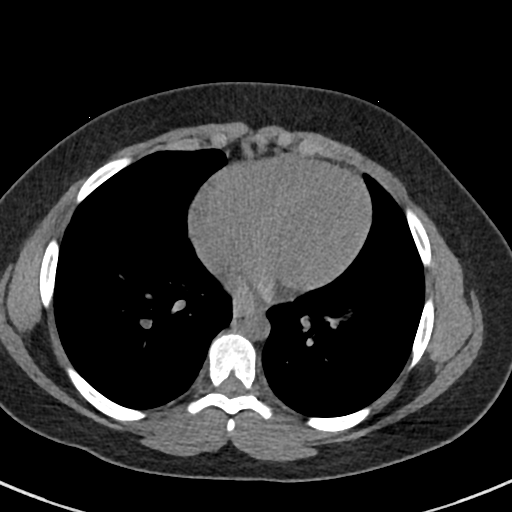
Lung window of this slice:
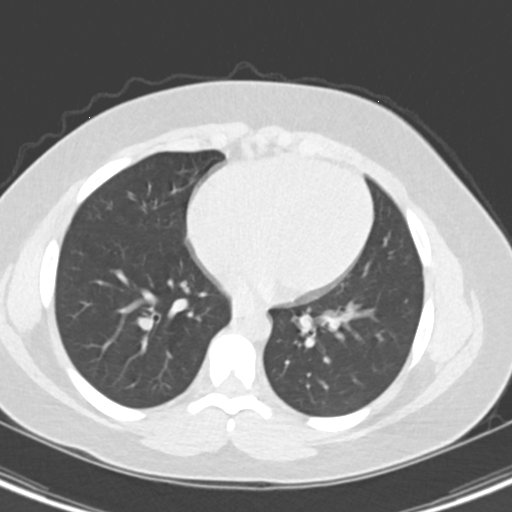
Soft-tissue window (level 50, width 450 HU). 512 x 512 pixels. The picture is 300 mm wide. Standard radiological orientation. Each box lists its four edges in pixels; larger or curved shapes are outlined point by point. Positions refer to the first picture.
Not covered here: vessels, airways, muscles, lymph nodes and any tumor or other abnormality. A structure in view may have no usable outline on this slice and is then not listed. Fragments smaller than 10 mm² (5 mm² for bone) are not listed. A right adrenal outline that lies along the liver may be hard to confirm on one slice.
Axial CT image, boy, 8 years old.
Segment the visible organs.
[{"structure": "vertebral canal", "location": ["left=218, top=377, right=245, bottom=396"]},
{"structure": "right lung", "location": ["outline (211, 148) (221, 151) (226, 161) (193, 192) (187, 206) (187, 239) (201, 265) (231, 299) (231, 318) (209, 342) (195, 378) (182, 393) (145, 409) (121, 405) (101, 393) (77, 371) (60, 340) (54, 314) (54, 289) (64, 233) (76, 209) (99, 186) (131, 164) (155, 152) (195, 152) with a hole (145, 291) (154, 299) (146, 300) (143, 297) with a hole (177, 299) (184, 299) (186, 307) (170, 315) (171, 306) with a hole (141, 317) (153, 320) (148, 330) (137, 322)"]},
{"structure": "left lung", "location": ["outline (366, 177) (372, 178) (399, 207) (419, 255) (423, 267) (423, 306) (419, 322) (411, 350) (399, 374) (378, 397) (344, 415) (305, 415) (287, 405) (272, 390) (266, 378) (262, 351) (272, 329) (267, 312) (273, 306) (293, 302) (331, 284) (358, 257) (374, 217) with a hole (349, 305) (354, 314) (335, 330) (321, 322) (326, 313) (340, 315) with a hole (305, 313) (312, 318) (312, 327) (303, 334) (299, 318) with a hole (310, 335) (314, 337) (314, 344) (308, 347) (305, 339)"]},
{"structure": "heart", "location": ["outline (279, 155) (325, 160) (351, 170) (367, 191) (370, 223) (360, 248) (335, 277) (288, 299) (254, 310) (248, 302) (234, 296) (201, 261) (188, 233) (188, 213) (199, 189) (221, 168) (243, 160)"]},
{"structure": "esophagus", "location": ["left=233, top=301, right=247, bottom=318"]},
{"structure": "bone", "location": ["left=39, top=242, right=57, bottom=305", "outline (69, 370) (75, 372) (92, 388) (108, 400) (124, 408) (137, 411) (141, 413) (143, 416) (134, 420) (120, 420) (104, 413) (82, 395) (74, 384) (69, 374)", "outline (122, 159) (126, 159) (128, 160) (128, 162) (95, 187) (82, 199) (78, 200) (78, 194) (82, 186) (96, 171) (110, 162)", "outline (210, 393) (222, 394) (229, 399) (239, 396) (252, 395) (269, 409) (270, 416) (265, 418) (251, 408) (243, 408) (235, 413) (228, 413) (219, 406) (212, 404) (194, 413) (189, 411) (188, 408) (192, 403) (196, 402)", "left=210, top=334, right=255, bottom=388", "left=227, top=419, right=234, bottom=430", "outline (366, 409) (368, 412) (360, 421) (351, 427) (342, 430) (320, 430) (308, 423) (312, 418) (342, 417)", "outline (409, 211) (419, 220) (426, 233) (430, 245) (429, 263) (424, 263) (422, 260) (412, 235) (407, 217)", "outline (429, 301) (431, 302) (433, 307) (433, 324) (430, 337) (419, 359) (412, 365) (414, 354) (414, 340) (416, 337) (416, 333) (418, 330) (424, 307) (426, 303)"]},
{"structure": "body surface (skin)", "location": ["outline (211, 82) (269, 82) (317, 87) (343, 92) (383, 108) (429, 146) (510, 242) (510, 381) (481, 418) (457, 438) (406, 461) (336, 479) (304, 482) (197, 479) (143, 473) (113, 465) (47, 439) (1, 411) (1, 193) (57, 143) (104, 112) (158, 92)"]}]